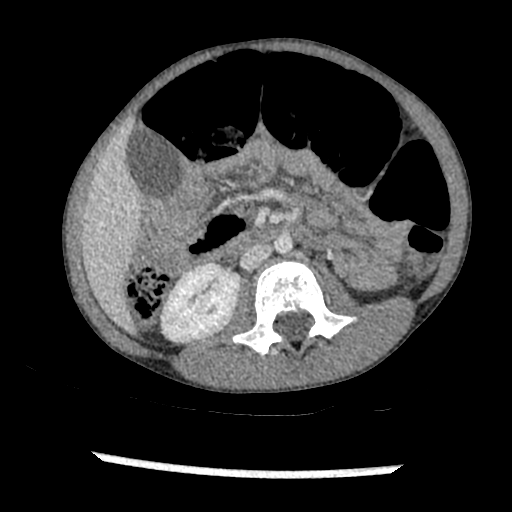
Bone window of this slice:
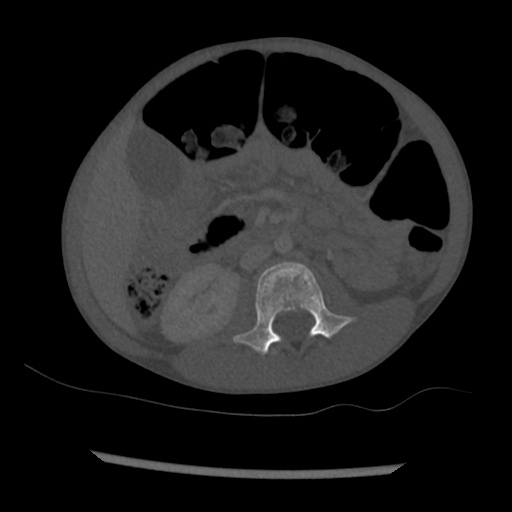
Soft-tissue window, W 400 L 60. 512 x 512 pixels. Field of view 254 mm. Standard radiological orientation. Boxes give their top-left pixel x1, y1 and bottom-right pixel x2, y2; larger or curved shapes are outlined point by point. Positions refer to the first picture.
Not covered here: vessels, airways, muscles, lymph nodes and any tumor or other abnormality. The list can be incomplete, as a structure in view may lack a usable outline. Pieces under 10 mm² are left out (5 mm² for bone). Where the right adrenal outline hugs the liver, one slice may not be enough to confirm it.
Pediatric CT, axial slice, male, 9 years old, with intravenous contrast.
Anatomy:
- Liver: outline [130, 116, 134, 123, 127, 135, 124, 156, 130, 180, 140, 197, 140, 207, 120, 292, 135, 335, 120, 328, 99, 304, 86, 275, 81, 245, 83, 214, 98, 164, 109, 140]
- Gallbladder: outline [138, 125, 145, 126, 164, 138, 181, 155, 183, 184, 176, 193, 167, 198, 159, 199, 144, 194, 137, 187, 130, 173, 126, 158, 126, 146, 131, 131]
- Small bowel: outline [260, 127, 284, 149, 309, 151, 336, 180, 363, 202, 373, 219, 388, 225, 406, 225, 400, 277, 395, 287, 374, 292, 352, 289, 338, 276, 322, 251, 308, 249, 292, 238, 290, 228, 302, 208, 289, 204, 286, 197, 301, 177, 282, 168, 267, 183, 256, 188, 247, 188, 234, 177, 223, 177, 217, 182, 211, 207, 214, 215, 234, 202, 247, 199, 257, 205, 256, 226, 285, 223, 273, 238, 245, 248, 232, 262, 197, 262, 174, 277, 152, 263, 130, 256, 143, 197, 160, 201, 172, 198, 185, 186, 184, 158, 202, 166, 236, 156, 247, 148]
- Large bowel: outline [131, 261, 153, 266, 173, 278, 173, 282, 161, 303, 154, 325, 146, 330, 140, 330, 137, 327, 122, 293, 122, 280, 126, 268]; outline [243, 47, 260, 51, 293, 50, 327, 58, 372, 77, 391, 92, 407, 127, 432, 146, 449, 193, 447, 240, 439, 260, 427, 276, 412, 277, 405, 271, 404, 250, 408, 231, 405, 222, 388, 223, 375, 218, 366, 202, 336, 178, 312, 152, 305, 148, 282, 146, 263, 124, 238, 153, 199, 164, 160, 133, 140, 122, 143, 105, 166, 84, 202, 62]
- Right kidney: outline [203, 263, 217, 263, 228, 271, 240, 274, 233, 314, 220, 331, 207, 338, 187, 343, 169, 341, 163, 336, 159, 323, 162, 306, 177, 279, 189, 268]
- Bone: outline [285, 261, 303, 264, 311, 271, 321, 291, 323, 302, 330, 312, 354, 319, 328, 338, 321, 334, 310, 336, 309, 331, 315, 320, 306, 309, 298, 307, 295, 310, 282, 310, 275, 315, 272, 322, 272, 329, 281, 340, 273, 342, 267, 352, 262, 354, 245, 343, 235, 342, 233, 337, 248, 332, 256, 324, 256, 290, 262, 272]
- Body surface (skin): outline [267, 40, 297, 40, 332, 48, 358, 60, 421, 99, 442, 122, 461, 158, 471, 201, 469, 241, 461, 268, 439, 304, 397, 349, 367, 371, 337, 383, 296, 391, 216, 392, 181, 383, 139, 365, 115, 351, 96, 334, 79, 310, 68, 284, 62, 251, 63, 214, 71, 184, 90, 148, 114, 117, 150, 83, 178, 63, 202, 52, 239, 49]